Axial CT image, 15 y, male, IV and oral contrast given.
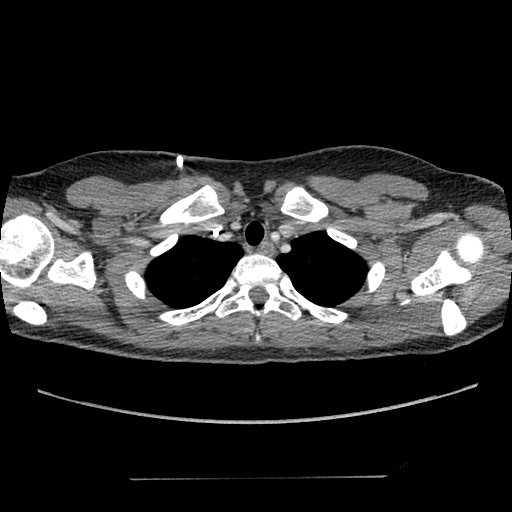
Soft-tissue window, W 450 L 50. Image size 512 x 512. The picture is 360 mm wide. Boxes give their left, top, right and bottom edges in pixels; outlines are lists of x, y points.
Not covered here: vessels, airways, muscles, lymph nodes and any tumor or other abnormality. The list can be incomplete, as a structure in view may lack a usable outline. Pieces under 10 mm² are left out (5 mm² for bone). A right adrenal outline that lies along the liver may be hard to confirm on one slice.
Outlined structures:
Spinal canal: left=249, top=287, right=267, bottom=304. The right lung is at outline (185, 236) (197, 236) (222, 243) (233, 242) (243, 253) (218, 289) (194, 305) (176, 307) (152, 292) (146, 281) (146, 271) (156, 258) (174, 247). Left lung: outline (313, 232) (320, 232) (350, 250) (363, 261) (366, 268) (359, 288) (346, 299) (333, 305) (320, 305) (311, 301) (294, 286) (290, 276) (280, 266) (280, 256) (292, 250) (293, 240). The esophagus is at left=258, top=241, right=273, bottom=255. Skeleton: outline (21, 215) (27, 215) (40, 221) (50, 232) (53, 239) (52, 257) (37, 277) (25, 287) (15, 286) (6, 280) (2, 276) (0, 265) (3, 226); left=13, top=301, right=46, bottom=324; left=48, top=252, right=95, bottom=289; left=125, top=271, right=144, bottom=298; outline (174, 233) (177, 235) (177, 240) (170, 248) (157, 255) (152, 255) (150, 253) (151, 249); outline (206, 185) (211, 187) (216, 193) (217, 201) (223, 209) (223, 212) (212, 214) (204, 220) (188, 223) (175, 222) (164, 224) (162, 222) (161, 216) (170, 206); outline (256, 254) (273, 260) (280, 272) (275, 279) (263, 278) (253, 285) (249, 284) (251, 287) (248, 290) (248, 297) (252, 303) (252, 310) (233, 311) (219, 317) (214, 309) (197, 319) (180, 325) (174, 325) (162, 319) (161, 316) (168, 311) (184, 310) (200, 304) (220, 290) (231, 279) (235, 282) (235, 285) (221, 299) (218, 304) (219, 307) (225, 300) (240, 290) (241, 284) (233, 274) (238, 263) (244, 257); outline (284, 276) (289, 279) (293, 288) (311, 303) (319, 307) (332, 308) (343, 312) (346, 316) (337, 323) (324, 321) (314, 316) (309, 309) (299, 303) (297, 304) (297, 307) (300, 315) (296, 319) (289, 320) (285, 318) (281, 312) (272, 309) (265, 312) (264, 305) (270, 296) (265, 284) (273, 283) (277, 287) (279, 294) (283, 296) (285, 294) (280, 288) (279, 283); left=281, top=187, right=327, bottom=223; outline (328, 228) (333, 228) (350, 236) (357, 243) (352, 248) (337, 241) (328, 234); left=368, top=263, right=384, bottom=291; outline (442, 251) (446, 251) (460, 267) (465, 268) (470, 273) (470, 278) (463, 283) (450, 283) (429, 294) (416, 295) (412, 289) (412, 280) (431, 267); left=441, top=299, right=465, bottom=335; left=457, top=234, right=482, bottom=262. The outer skin contour is at outline (348, 145) (398, 150) (446, 170) (480, 176) (499, 187) (510, 215) (511, 279) (503, 318) (491, 335) (476, 343) (432, 355) (225, 364) (121, 357) (30, 339) (12, 328) (1, 296) (0, 228) (10, 187) (17, 177) (83, 154) (106, 150) (155, 150) (228, 160) (265, 160).